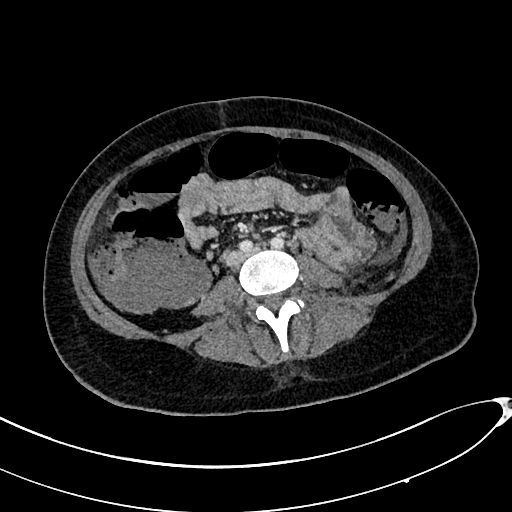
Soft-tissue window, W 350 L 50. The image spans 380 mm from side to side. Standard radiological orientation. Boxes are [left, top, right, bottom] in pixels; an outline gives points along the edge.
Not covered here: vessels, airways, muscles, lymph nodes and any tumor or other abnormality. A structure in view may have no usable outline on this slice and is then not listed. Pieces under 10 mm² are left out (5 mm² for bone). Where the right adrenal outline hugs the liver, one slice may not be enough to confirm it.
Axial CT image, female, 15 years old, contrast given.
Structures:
Small bowel: outline 203,172 215,181 223,182 273,176 304,196 332,192 337,186 344,186 355,218 371,231 377,239 378,248 358,267 336,270 304,249 295,233 297,228 315,223 318,215 315,212 295,213 272,205 251,212 198,215 192,221 195,225 212,224 219,235 206,240 199,249 193,249 178,214 178,199 184,186
Large bowel: outline 234,131 262,132 279,138 316,138 343,146 351,153 349,170 358,165 365,166 393,182 405,205 402,224 394,232 385,232 374,226 353,202 344,183 344,172 334,179 322,179 291,173 276,161 248,177 223,180 204,165 175,198 163,205 179,217 187,250 203,260 211,270 213,279 209,289 196,303 181,309 159,307 152,313 135,315 114,307 97,289 86,257 96,244 114,239 106,220 115,210 116,188 139,168 178,150 198,147 220,134
Bone: outline 271,250 283,252 290,256 297,265 297,276 293,283 284,289 276,292 253,295 243,288 240,282 240,271 249,258 260,252; outline 286,300 291,300 295,302 299,308 299,311 292,314 287,321 287,351 284,351 272,327 265,320 258,319 256,315 256,310 261,305 268,309 273,314 274,317 277,318 279,316 280,308 285,303; [298, 300, 303, 306]
Body surface (skin): outline 246,96 292,98 338,110 396,142 437,178 461,211 477,248 479,267 473,331 457,350 408,375 357,395 314,405 279,411 252,410 232,415 168,415 115,405 90,391 72,375 48,334 43,301 44,264 58,212 71,187 90,162 137,124 179,106